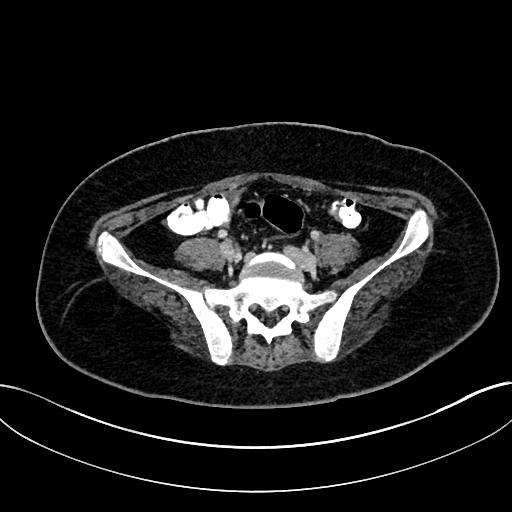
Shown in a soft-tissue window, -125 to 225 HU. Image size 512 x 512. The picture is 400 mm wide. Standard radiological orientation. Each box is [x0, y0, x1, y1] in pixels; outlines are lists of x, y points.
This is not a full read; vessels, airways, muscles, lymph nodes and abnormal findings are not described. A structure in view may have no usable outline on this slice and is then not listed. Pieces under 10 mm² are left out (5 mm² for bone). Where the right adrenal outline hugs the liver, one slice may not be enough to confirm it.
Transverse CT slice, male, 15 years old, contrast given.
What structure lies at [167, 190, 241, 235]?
Small intestine.
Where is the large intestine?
At [240, 192, 305, 235]; [328, 197, 361, 228]; about 15.7 cm² on this slice.
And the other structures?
- Skeleton: outline 104,232 114,238 128,257 145,272 181,288 197,291 202,295 204,303 222,321 230,337 230,353 224,363 221,364 212,359 202,326 189,302 182,294 151,277 127,270 103,258 102,245 98,241; outline 255,277 298,282 307,294 328,292 334,296 334,299 312,307 306,312 307,321 293,320 289,333 273,336 268,342 260,333 248,331 248,323 244,317 235,321 230,316 228,305 221,303 210,305 206,299 206,290 229,290 238,286 244,278 with a hole 254,302 269,310 284,303 290,308 290,312 269,329 247,310 247,307; outline 263,253 274,253 285,256 294,264 294,266 292,268 289,268 282,263 273,260 250,264 253,258; outline 419,211 424,213 427,225 425,239 413,250 381,268 353,295 334,357 326,360 318,355 315,349 314,336 326,312 348,288 368,276 396,252 404,238 410,219
- Outer skin contour: outline 260,122 302,122 370,134 394,144 423,150 456,172 483,207 497,250 497,293 484,321 450,351 392,385 355,397 302,407 233,409 153,399 107,385 67,365 46,339 36,310 36,285 44,246 52,223 66,199 95,170 140,146 185,132